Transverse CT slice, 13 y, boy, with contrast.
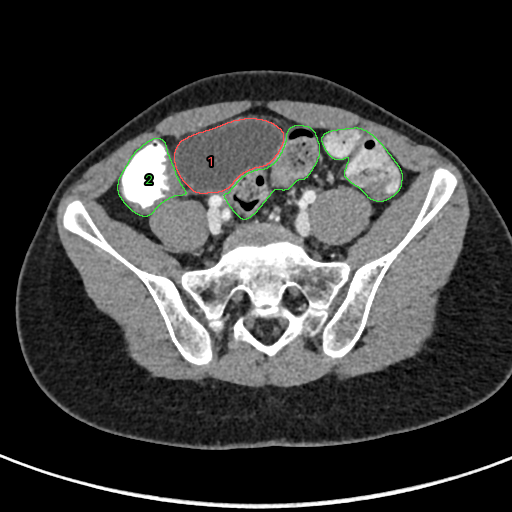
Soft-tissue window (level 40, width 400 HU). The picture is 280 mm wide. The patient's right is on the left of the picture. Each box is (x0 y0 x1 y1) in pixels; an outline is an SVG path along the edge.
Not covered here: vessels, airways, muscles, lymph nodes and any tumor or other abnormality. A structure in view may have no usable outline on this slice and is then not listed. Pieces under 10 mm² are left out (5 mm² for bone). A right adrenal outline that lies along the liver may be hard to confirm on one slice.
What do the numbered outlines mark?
1: bladder
2: large bowel
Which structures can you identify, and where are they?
- Large bowel: outline M153 138H160L165 142L175 173L186 193L170 197L151 214L142 216L132 211L123 202L118 194L117 184L134 152Z; outline M294 125L308 126L315 132L319 143V156L315 165L307 177L297 180L288 189H275L254 214L246 219L240 218L223 195L246 173L272 164L282 151L288 129Z; outline M354 127L372 134L401 170V186L393 196L386 200L376 201L367 197L344 176L348 158H332L322 144L321 137L324 133Z
- Bladder: outline M244 118L266 120L281 129L283 142L278 153L266 165L241 174L222 191H193L182 180L175 166L174 152L179 142L198 132Z
- Bone: outline M75 201L81 203L104 240L126 261L139 270L167 278L172 282L186 311L207 333L211 351V358L207 363H193L180 352L172 340L153 296L135 272L109 252L64 226L63 218L66 209Z; outline M279 242L300 247L317 262L344 263L349 271L325 311L327 314L319 331L311 335L301 330L269 355L242 339L241 335L236 338L234 326L241 319L244 328L258 342L264 346L273 345L290 324L282 314L283 310L299 318L310 305L300 292L287 285L277 303L278 310L274 314L261 315L256 313L257 306L246 290L231 291L221 312L222 316L228 315L229 318L217 334L205 311L183 286L182 276L187 272L212 268L237 247H262Z; outline M440 168L447 170L456 179L450 196L388 266L374 294L363 329L350 349L340 357L328 355L324 351V331L344 302L355 273L367 263L389 253L406 236L422 209L434 173Z
- Body surface (skin): outline M238 70H286L336 82L426 132L444 144L473 173L510 224L509 383L464 413L390 437L332 447L263 446L223 451L183 449L119 437L75 419L44 393L34 380L20 348L16 331V286L26 251L54 191L91 150L157 100L195 80Z